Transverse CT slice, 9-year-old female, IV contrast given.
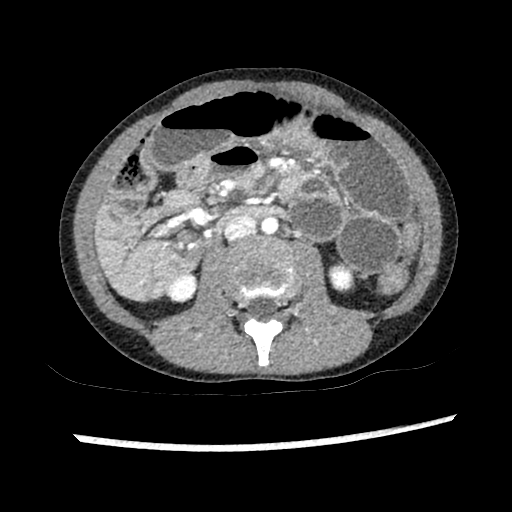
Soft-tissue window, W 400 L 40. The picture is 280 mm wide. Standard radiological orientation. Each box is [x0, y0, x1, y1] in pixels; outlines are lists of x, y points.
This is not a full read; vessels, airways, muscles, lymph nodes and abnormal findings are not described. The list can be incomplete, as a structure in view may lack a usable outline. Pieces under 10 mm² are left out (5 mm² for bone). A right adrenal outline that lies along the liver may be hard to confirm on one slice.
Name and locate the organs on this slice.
[{"structure": "small intestine", "location": ["outline 248,88 265,89 284,98 313,104 334,117 359,123 380,140 406,173 414,190 413,206 398,230 400,254 384,270 366,274 345,263 330,239 304,237 277,215 266,214 258,218 239,214 226,223 219,242 209,248 192,268 175,276 158,297 135,301 122,296 107,281 94,248 100,206 107,202 128,218 137,217 154,207 175,185 176,179 155,169 150,161 148,144 153,125 181,106"]},
{"structure": "large intestine", "location": ["outline 144,136 146,138 145,153 147,160 158,177 158,183 146,195 145,204 140,212 137,215 129,216 124,214 113,201 105,199 104,195 108,181 117,166 138,140", "outline 410,218 414,218 420,222 422,227 422,239 420,247 411,264 411,276 409,283 404,289 393,295 375,295 374,286 377,278 401,260 404,255 402,227"]},
{"structure": "right kidney", "location": ["[168, 274, 196, 301]"]},
{"structure": "spinal canal", "location": ["[247, 298, 279, 322]"]},
{"structure": "left kidney", "location": ["[329, 265, 353, 291]"]},
{"structure": "bones", "location": ["[241, 284, 287, 297]", "outline 250,319 254,319 261,323 267,323 274,319 282,325 281,330 271,340 270,350 268,352 268,363 266,365 261,366 258,363 258,353 254,339 244,330 244,324"]},
{"structure": "skin surface", "location": ["outline 264,67 310,70 348,84 383,106 421,142 445,176 455,205 457,247 451,274 439,300 409,337 377,361 347,375 305,382 252,379 225,383 201,383 165,375 118,351 78,307 66,282 60,257 60,217 64,200 76,172 96,145 125,117 150,99 201,74 232,68"]}]